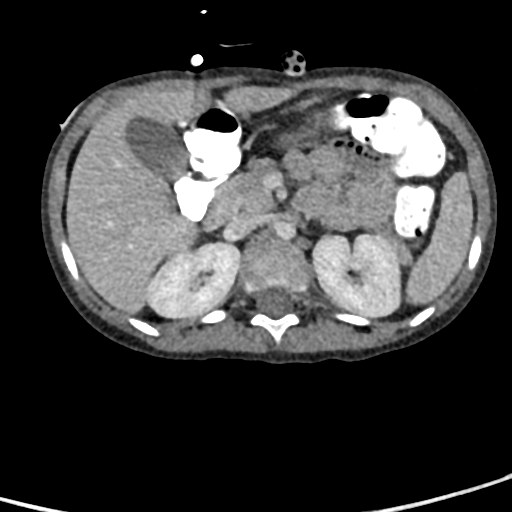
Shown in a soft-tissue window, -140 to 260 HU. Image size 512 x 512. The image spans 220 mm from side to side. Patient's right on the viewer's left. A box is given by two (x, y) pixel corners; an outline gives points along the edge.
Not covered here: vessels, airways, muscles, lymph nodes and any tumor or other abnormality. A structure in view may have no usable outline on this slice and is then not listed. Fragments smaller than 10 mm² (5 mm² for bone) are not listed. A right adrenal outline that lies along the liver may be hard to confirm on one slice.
Pediatric CT, axial slice, female aged 4, with contrast.
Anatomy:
Vertebral canal: outline (268, 289) (282, 290) (289, 297) (291, 303) (290, 308) (288, 312) (283, 316) (273, 318) (267, 315) (262, 310) (261, 297) (263, 292). The liver is at outline (196, 88) (208, 89) (212, 96) (209, 106) (197, 115) (178, 119) (171, 125) (162, 119) (140, 114) (129, 119) (123, 129) (123, 138) (131, 154) (151, 174) (167, 183) (178, 213) (198, 228) (192, 247) (170, 256) (151, 275) (145, 285) (142, 309) (136, 314) (126, 313) (96, 292) (73, 252) (66, 221) (72, 170) (94, 125) (119, 103) (150, 92); outline (245, 86) (289, 87) (297, 89) (298, 92) (293, 97) (281, 103) (254, 112) (241, 114) (233, 111) (227, 106) (223, 98) (223, 93) (226, 90). The gallbladder is at outline (141, 116) (150, 117) (167, 124) (180, 138) (187, 152) (187, 168) (181, 177) (168, 180) (156, 175) (130, 149) (125, 136) (125, 128) (131, 120). Spleen: outline (456, 172) (465, 173) (469, 188) (472, 209) (469, 245) (459, 269) (443, 291) (428, 302) (414, 304) (409, 302) (406, 296) (408, 279) (432, 240) (443, 188). Stomach: outline (317, 111) (324, 111) (329, 118) (330, 128) (326, 133) (309, 139) (284, 151) (276, 151) (273, 149) (270, 144) (272, 139) (301, 118). Pancreas at outline (258, 159) (271, 159) (277, 165) (273, 171) (264, 173) (261, 176) (261, 181) (264, 187) (261, 193) (257, 195) (246, 195) (238, 189) (237, 182) (242, 175) (251, 169) (254, 161); outline (387, 221) (391, 223) (393, 231) (400, 241) (411, 252) (411, 261) (409, 265) (405, 268) (401, 266) (396, 252) (396, 248) (382, 235) (367, 230) (367, 227) (370, 225) (379, 224). The duodenum is at outline (237, 175) (239, 175) (235, 186) (240, 194) (247, 197) (255, 197) (270, 192) (276, 203) (275, 208) (272, 211) (261, 214) (240, 214) (219, 227) (206, 231) (201, 223) (209, 204) (215, 196) (216, 189); (290, 199)-(322, 212). Small bowel: outline (333, 133) (347, 133) (370, 150) (387, 156) (386, 162) (398, 179) (388, 219) (340, 231) (312, 217) (324, 212) (320, 200) (294, 198) (280, 161) (289, 151). Large bowel at outline (215, 98) (221, 100) (241, 123) (239, 146) (242, 159) (237, 168) (213, 190) (213, 197) (202, 218) (196, 221) (179, 212) (171, 188) (174, 182) (187, 173) (190, 165) (188, 148) (176, 125) (181, 120) (190, 121) (203, 113); outline (361, 92) (404, 97) (425, 113) (439, 133) (446, 151) (438, 174) (402, 178) (390, 167) (385, 153) (368, 147) (348, 131) (332, 130) (332, 119) (326, 108); outline (406, 182) (426, 185) (434, 191) (427, 241) (419, 251) (410, 248) (401, 239) (395, 229) (391, 214) (395, 192). Right kidney: outline (220, 241) (235, 246) (240, 254) (235, 280) (223, 299) (203, 314) (182, 318) (163, 317) (149, 306) (145, 297) (148, 284) (168, 260) (183, 252) (196, 250) (204, 244). Left kidney: outline (363, 233) (381, 236) (393, 247) (399, 262) (401, 302) (396, 311) (381, 317) (366, 317) (336, 306) (323, 291) (312, 263) (313, 250) (323, 236) (344, 236) (352, 252) (354, 240). Bone: (62, 243)-(77, 278); (130, 319)-(157, 335); (202, 310)-(225, 322); outline (258, 314) (262, 314) (272, 320) (278, 320) (288, 314) (293, 314) (298, 319) (298, 321) (295, 324) (289, 325) (284, 330) (279, 340) (276, 340) (265, 327) (261, 325) (255, 325) (251, 322) (251, 320); (337, 314)-(368, 324); (410, 307)-(433, 325); (469, 236)-(480, 268). The body surface (skin) is at outline (214, 66) (260, 66) (294, 76) (324, 66) (391, 68) (430, 82) (459, 107) (475, 129) (489, 159) (497, 196) (497, 223) (489, 264) (477, 290) (444, 327) (406, 347) (353, 361) (266, 363) (228, 358) (168, 359) (136, 351) (109, 339) (74, 308) (48, 258) (40, 219) (44, 170) (64, 121) (87, 96) (122, 78) (156, 70) (200, 72).